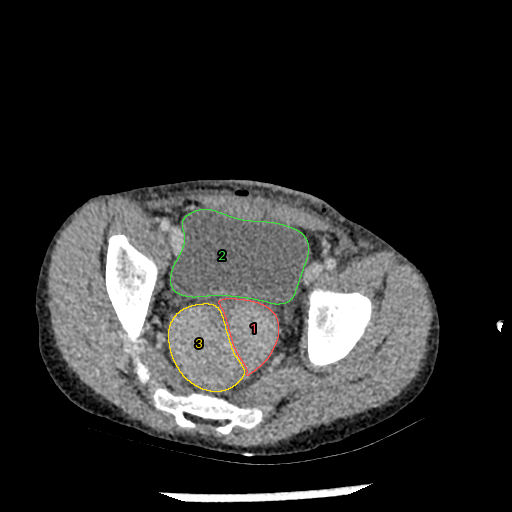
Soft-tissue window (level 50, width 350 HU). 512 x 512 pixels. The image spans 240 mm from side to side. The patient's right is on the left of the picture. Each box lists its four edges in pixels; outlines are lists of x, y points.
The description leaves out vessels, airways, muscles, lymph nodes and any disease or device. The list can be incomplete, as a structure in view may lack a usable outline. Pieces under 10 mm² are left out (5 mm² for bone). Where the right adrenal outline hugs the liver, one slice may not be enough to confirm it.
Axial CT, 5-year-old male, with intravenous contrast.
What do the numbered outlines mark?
1: large bowel
2: bladder
3: rectum
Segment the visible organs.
Rectum: outline (203, 303) (213, 304) (220, 310) (233, 352) (244, 369) (242, 378) (235, 385) (221, 391) (202, 389) (187, 380) (176, 366) (169, 348) (168, 329) (176, 313) (188, 306); area 10.6 cm². The bladder is at outline (199, 209) (211, 209) (243, 220) (279, 223) (301, 232) (308, 243) (308, 254) (293, 297) (285, 303) (275, 304) (238, 296) (192, 297) (175, 292) (170, 284) (170, 275) (184, 243) (182, 220); area 22.2 cm². Large bowel at outline (225, 298) (258, 302) (268, 307) (277, 318) (278, 337) (270, 355) (248, 375) (246, 375) (246, 368) (233, 346) (224, 313) (218, 303) (219, 300); area 6.5 cm². Bone at outline (113, 235) (125, 236) (128, 243) (156, 267) (156, 278) (148, 308) (139, 334) (134, 341) (128, 336) (118, 318) (106, 289) (107, 250) (109, 239); left=138, top=363, right=148, bottom=381; outline (158, 389) (165, 390) (177, 397) (187, 398) (192, 394) (199, 394) (220, 399) (240, 409) (258, 410) (261, 412) (261, 418) (252, 427) (247, 428) (235, 424) (229, 432) (222, 433) (217, 429) (230, 424) (232, 422) (231, 419) (215, 419) (182, 411) (183, 417) (194, 425) (193, 427) (183, 427) (177, 423) (175, 416) (171, 412) (156, 406) (154, 395); outline (320, 290) (342, 294) (356, 292) (366, 297) (371, 305) (368, 322) (353, 347) (338, 360) (323, 365) (315, 364) (310, 360) (307, 345) (310, 297) (314, 291). The body surface (skin) is at outline (216, 179) (265, 182) (315, 196) (384, 240) (420, 271) (435, 301) (439, 336) (431, 374) (409, 404) (385, 421) (323, 447) (292, 455) (246, 457) (152, 437) (96, 416) (76, 405) (62, 392) (42, 358) (36, 316) (40, 269) (60, 226) (77, 208) (98, 196) (147, 186).